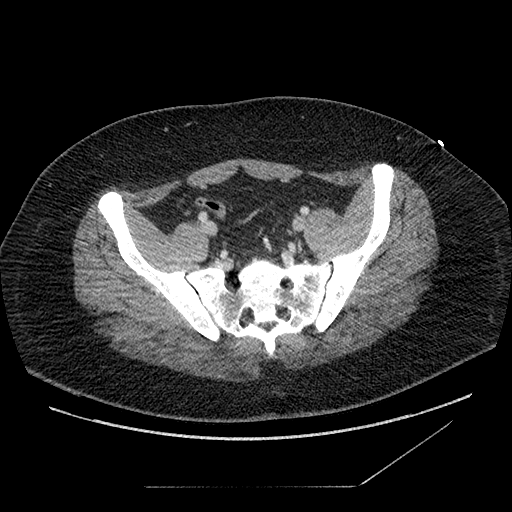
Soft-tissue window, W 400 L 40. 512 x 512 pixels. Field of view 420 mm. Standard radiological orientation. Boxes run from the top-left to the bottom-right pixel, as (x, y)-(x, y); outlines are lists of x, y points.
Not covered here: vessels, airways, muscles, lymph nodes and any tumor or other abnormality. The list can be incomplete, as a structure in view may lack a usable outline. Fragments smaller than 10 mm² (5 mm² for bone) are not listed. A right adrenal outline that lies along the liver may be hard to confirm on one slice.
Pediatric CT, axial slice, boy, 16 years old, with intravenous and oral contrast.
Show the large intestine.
At (196, 196)-(226, 218); 3.2 cm².
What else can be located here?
- Bones: outline (378, 164) (390, 167) (393, 172) (389, 225) (384, 238) (364, 264) (344, 304) (329, 325) (321, 331) (312, 322) (292, 336) (278, 335) (271, 352) (257, 337) (236, 336) (221, 327) (218, 337) (210, 339) (196, 330) (152, 283) (126, 263) (114, 232) (98, 206) (100, 199) (109, 192) (120, 196) (133, 243) (156, 270) (166, 273) (182, 271) (187, 275) (219, 266) (225, 287) (237, 289) (241, 286) (240, 273) (254, 262) (267, 262) (283, 269) (291, 263) (311, 266) (326, 263) (331, 268) (335, 257) (359, 248) (372, 226) (372, 170) with a hole (284, 278) (289, 280) (286, 288) (280, 284) with a hole (277, 305) (288, 308) (282, 318) (276, 315) with a hole (248, 306) (254, 311) (257, 321) (275, 320) (277, 325) (269, 332) (252, 324) (241, 327) (237, 321) (241, 311)
- Skin surface: outline (268, 96) (334, 100) (403, 122) (442, 144) (499, 195) (509, 215) (511, 272) (509, 295) (493, 346) (447, 373) (366, 407) (323, 417) (243, 425) (205, 425) (145, 417) (95, 403) (33, 375) (26, 367) (14, 338) (2, 295) (0, 243) (41, 172) (70, 146) (117, 120) (173, 106) (223, 104)